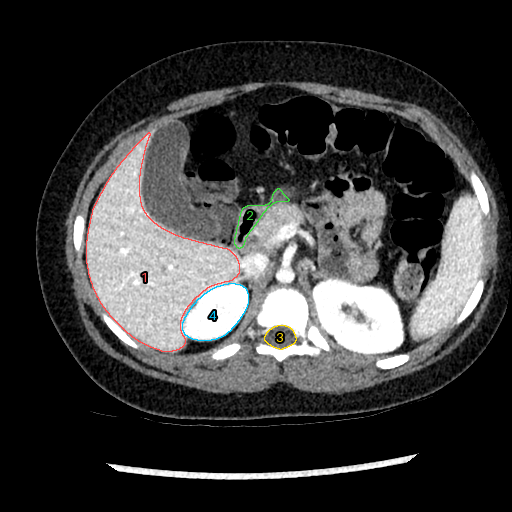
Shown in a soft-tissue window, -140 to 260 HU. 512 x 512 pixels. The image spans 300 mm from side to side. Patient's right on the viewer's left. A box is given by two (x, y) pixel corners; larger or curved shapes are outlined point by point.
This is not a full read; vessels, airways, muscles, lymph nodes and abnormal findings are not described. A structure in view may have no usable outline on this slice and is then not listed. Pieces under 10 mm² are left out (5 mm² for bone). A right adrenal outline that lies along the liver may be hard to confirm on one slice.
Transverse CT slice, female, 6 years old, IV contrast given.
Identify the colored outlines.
1: liver
2: duodenum
3: vertebral canal
4: right kidney
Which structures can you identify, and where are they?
Vertebral canal: (264, 325)-(296, 349)
Liver: outline (148, 132) (150, 135) (139, 176) (140, 201) (146, 214) (176, 235) (229, 249) (239, 263) (236, 277) (208, 287) (187, 307) (180, 321) (185, 343) (172, 351) (161, 351) (138, 341) (109, 315) (92, 287) (86, 263) (86, 240) (92, 209) (116, 167)
Gallbladder: outline (170, 119) (181, 122) (188, 133) (180, 177) (189, 201) (193, 206) (211, 214) (219, 226) (218, 233) (208, 240) (188, 237) (161, 225) (148, 214) (142, 202) (141, 177) (150, 138) (159, 124)
Spleen: outline (465, 193) (473, 194) (477, 199) (485, 232) (484, 257) (477, 282) (461, 310) (442, 330) (428, 339) (415, 342) (408, 332) (408, 322) (438, 272) (448, 218) (458, 198)
Stomach: (280, 182)-(298, 198)
Pancreas: outline (279, 202) (295, 202) (305, 219) (304, 223) (286, 223) (277, 230) (275, 237) (283, 245) (276, 253) (271, 255) (253, 251) (246, 243) (248, 236) (265, 212) (271, 206)
Duodenum: outline (277, 188) (279, 188) (289, 200) (277, 201) (269, 206) (245, 238) (243, 246) (240, 248) (236, 247) (234, 244) (234, 237) (242, 208) (247, 205) (267, 204) (271, 200) (272, 194)
Small bowel: outline (341, 167) (369, 176) (386, 200) (378, 251) (379, 272) (365, 282) (353, 282) (320, 272) (315, 233) (301, 206) (303, 200) (317, 193) (322, 182)
Large bowel: outline (211, 113) (226, 115) (237, 128) (236, 142) (225, 155) (239, 181) (239, 208) (232, 242) (228, 246) (214, 242) (222, 230) (220, 222) (212, 212) (193, 203) (182, 177) (183, 172) (198, 163) (189, 148) (192, 129) (200, 118); outline (299, 93) (312, 93) (337, 104) (392, 114) (428, 136) (451, 159) (455, 185) (445, 197) (437, 262) (414, 302) (403, 301) (392, 283) (397, 260) (388, 228) (392, 220) (390, 201) (398, 187) (381, 170) (378, 153) (362, 155) (356, 151) (327, 149) (317, 159) (305, 159) (275, 140) (267, 149) (256, 149) (250, 144) (249, 129) (256, 120) (258, 106) (266, 102) (280, 102)
Right adrenal: (235, 276)-(245, 282)
Right kidney: outline (228, 283) (240, 284) (246, 288) (248, 293) (247, 307) (237, 323) (225, 335) (216, 339) (197, 340) (185, 335) (182, 330) (182, 322) (191, 306) (210, 289)
Left kidney: outline (328, 278) (354, 285) (379, 286) (389, 292) (397, 304) (402, 320) (401, 345) (390, 351) (365, 354) (345, 347) (328, 333) (320, 324) (312, 294) (313, 287)
Bone: (73, 216)-(84, 250); outline (104, 315) (106, 315) (114, 321) (137, 346) (134, 347) (129, 345) (120, 339) (105, 322) (103, 317); (212, 343)-(240, 359); outline (282, 288) (297, 291) (304, 297) (308, 306) (308, 319) (304, 332) (306, 335) (310, 326) (315, 326) (327, 342) (329, 349) (321, 348) (317, 354) (312, 355) (306, 353) (301, 355) (290, 354) (282, 360) (278, 360) (271, 354) (260, 354) (257, 352) (256, 348) (261, 344) (284, 349) (292, 344) (300, 346) (304, 340) (308, 346) (316, 347) (306, 335) (305, 337) (297, 335) (287, 325) (273, 325) (265, 331) (267, 328) (258, 322) (258, 314) (268, 294); (376, 355)-(408, 368); outline (480, 280) (483, 283) (483, 288) (477, 303) (469, 314) (458, 322) (457, 319) (461, 311) (471, 296) (476, 284); outline (472, 174) (474, 174) (479, 179) (487, 194) (487, 213) (484, 213) (481, 209) (480, 203) (472, 184)
Body surface (skin): outline (243, 40) (333, 42) (375, 50) (402, 60) (446, 88) (463, 107) (483, 140) (510, 213) (510, 298) (497, 329) (482, 352) (459, 376) (432, 395) (385, 411) (351, 415) (233, 421) (159, 417) (123, 403) (100, 387) (80, 366) (54, 326) (38, 276) (36, 224) (48, 179) (72, 136) (91, 110) (138, 70) (192, 48)